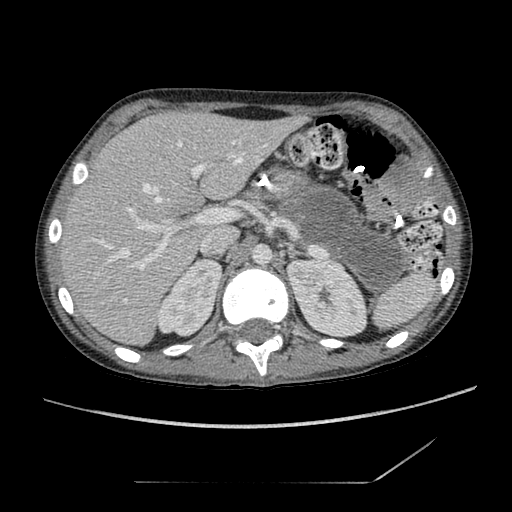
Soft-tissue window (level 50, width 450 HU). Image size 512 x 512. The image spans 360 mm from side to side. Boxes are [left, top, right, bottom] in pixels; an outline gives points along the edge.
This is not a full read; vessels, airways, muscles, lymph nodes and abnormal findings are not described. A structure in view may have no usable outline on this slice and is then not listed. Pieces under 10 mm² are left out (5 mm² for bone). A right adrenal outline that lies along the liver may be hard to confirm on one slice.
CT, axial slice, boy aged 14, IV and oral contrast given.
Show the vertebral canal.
At [242, 318, 272, 342].
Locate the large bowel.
At [286, 114, 347, 169]; outline 425,198 430,198 437,203 439,209 438,220 443,227 443,262 440,275 436,280 425,272 407,272 405,270 406,257 396,235 398,231 413,223 411,218 413,210; area 25.1 cm².
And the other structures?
Liver: outline 168,111 210,113 258,121 295,115 311,119 266,156 236,194 192,214 191,220 196,226 215,225 203,237 192,261 160,299 152,337 140,347 103,335 83,316 64,277 60,257 61,233 72,197 88,177 105,143 135,122; area 147.9 cm²
Right kidney: outline 201,258 214,260 221,267 221,276 212,311 204,324 188,336 181,336 173,330 164,333 158,326 160,306 184,273; area 16.2 cm²
Stomach: [246, 168, 307, 199]; area 7.4 cm²
Pancreas: outline 314,183 338,189 353,204 365,228 387,236 399,245 404,258 403,270 383,291 375,293 369,290 347,264 322,246 301,246 300,231 283,212 281,204; area 32.8 cm²
Left kidney: outline 304,259 332,260 343,265 355,282 365,304 366,325 362,331 342,337 323,333 309,324 296,301 286,268 293,260; area 22.7 cm²
Small bowel: outline 352,124 367,124 382,131 400,154 411,158 433,188 435,195 424,197 414,204 405,226 390,230 372,222 346,190 345,136; area 30.1 cm²
Spleen: [372, 273, 434, 328]; area 11.0 cm²
Bone: [49, 219, 61, 242]; [58, 287, 73, 313]; [73, 163, 87, 183]; [115, 347, 139, 362]; [164, 345, 191, 355]; outline 247,269 261,269 269,272 284,285 287,294 287,311 279,321 251,317 233,324 226,318 223,307 226,288 233,278; outline 276,335 278,335 281,338 281,345 276,350 271,351 269,353 266,360 266,372 263,375 261,375 255,366 253,360 247,354 238,351 236,349 236,346 240,341 246,341 254,346 259,346; [320, 339, 342, 348]; outline 403,331 407,332 407,337 399,345 395,347 389,347 386,345 386,343 393,336; [424, 167, 431, 177]; [440, 268, 453, 293]; [443, 206, 456, 224]
Body surface (skin): outline 156,88 356,92 377,96 405,111 432,141 451,170 463,196 471,227 471,266 467,284 444,327 421,350 394,363 348,379 285,387 183,387 152,383 102,367 83,355 59,329 40,292 34,258 40,215 61,167 102,114 126,96